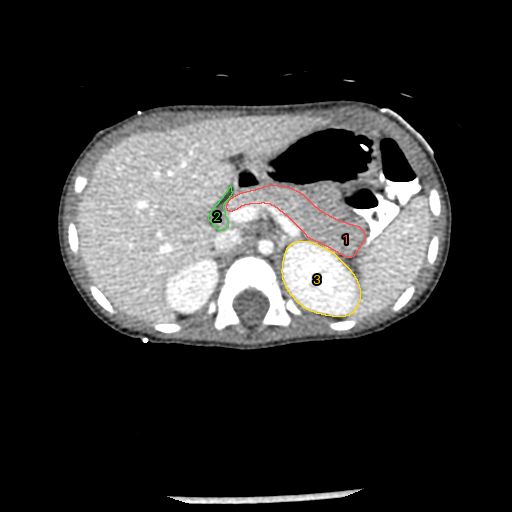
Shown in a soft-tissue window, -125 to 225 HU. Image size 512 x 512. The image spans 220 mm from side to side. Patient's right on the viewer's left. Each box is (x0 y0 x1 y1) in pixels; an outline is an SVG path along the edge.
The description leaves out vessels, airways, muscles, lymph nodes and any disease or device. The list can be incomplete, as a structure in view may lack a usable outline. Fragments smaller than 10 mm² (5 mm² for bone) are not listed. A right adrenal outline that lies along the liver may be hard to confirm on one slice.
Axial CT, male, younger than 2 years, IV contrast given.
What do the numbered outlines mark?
1: pancreas
2: duodenum
3: left kidney
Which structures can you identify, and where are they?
| Organ or tissue | Where |
|---|---|
| Spinal canal | (233 288 268 321) |
| Liver | outline M272 115L313 116L327 121L247 159V152L243 149L224 157L234 172L205 217L215 231L210 254L173 269L163 283L162 300L175 314L174 319L167 322L145 321L115 306L88 273L77 231L80 202L98 161L116 144L138 132L167 130L219 118Z |
| Spleen | outline M419 194L428 203L430 228L427 247L417 272L389 305L373 313H356L362 300L356 264Z |
| Stomach | outline M329 124L363 130L374 138L377 163L371 175L352 184H266L233 190L234 175L247 161L304 132Z |
| Pancreas | outline M268 185L292 188L303 194L326 214L359 226L365 238L355 254L347 257L310 239L286 215L269 203H250L232 211L227 210L226 204L233 196Z |
| Duodenum | (208 185 232 230) |
| Small intestine | outline M320 185L335 186L340 191V198L344 206L357 216L361 220V222H351L327 212L318 206L301 190V188H312Z |
| Large intestine | (225 152 245 166); outline M381 135L391 136L399 142L411 161L422 187L366 247L367 227L362 218L346 206L342 194L347 187L361 184L377 172L380 163L378 137Z |
| Right kidney | (164 258 218 314) |
| Left kidney | outline M297 241L313 242L333 252L351 270L360 288V299L352 313L345 316L316 313L303 307L289 293L282 279V261L286 248Z |
| Bones | (68 224 78 251); (75 177 86 192); (91 286 112 311); (155 323 179 332); outline M245 257H254L264 261L275 275V281L284 302L283 305L285 306L291 300L299 311L296 314L287 308L285 309L289 318L286 325L264 323L270 301L260 289L249 285L239 291L232 300L231 306L238 318L237 323L227 324L221 328L216 327L218 298L225 284L226 274L237 260Z; (331 320 354 330); (394 287 413 310); (428 237 438 262); (429 190 440 215) |
| Skin surface | outline M322 100H355L397 114L427 143L439 167L451 208L449 249L433 290L412 313L388 327L359 337L261 349H228L137 339L107 325L86 304L62 258L58 208L72 166L99 132L133 114L158 106L287 105Z |